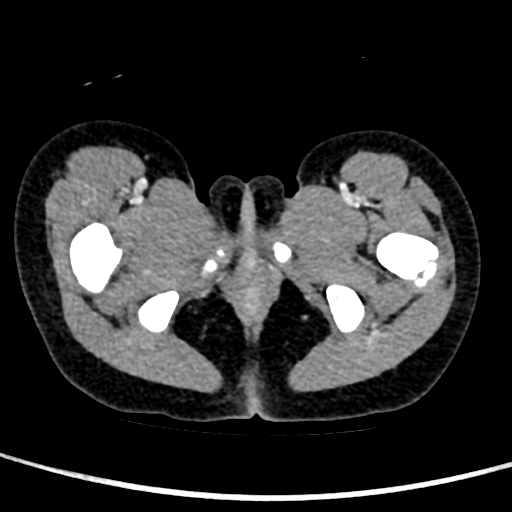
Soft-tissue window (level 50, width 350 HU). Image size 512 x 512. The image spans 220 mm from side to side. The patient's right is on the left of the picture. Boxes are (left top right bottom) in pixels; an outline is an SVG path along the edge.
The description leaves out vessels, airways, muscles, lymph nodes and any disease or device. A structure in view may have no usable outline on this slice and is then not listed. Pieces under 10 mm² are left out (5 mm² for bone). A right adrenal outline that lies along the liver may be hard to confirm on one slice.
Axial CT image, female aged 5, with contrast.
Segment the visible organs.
- Rectum: (239 281 268 318)
- Upper right femur: outline M92 224L104 225L113 244L122 250V254L109 278L98 293H92L80 284L74 274L70 261V244L72 240L78 233Z
- Upper left femur: (376 232 438 287)
- Remaining bones: (138 291 178 332); (204 260 216 271); (274 242 290 262); (326 285 364 332); (418 271 423 278)
- Body surface (skin): outline M95 119L130 122L160 134L179 151L195 179L204 185L232 176L288 179L313 147L327 138L353 130H390L426 146L445 164L463 191L475 221L480 248L479 290L473 314L443 374L423 396L403 408L331 422L276 423L250 419L184 422L118 411L84 394L58 369L30 313L16 268L13 224L18 189L37 150L64 128Z